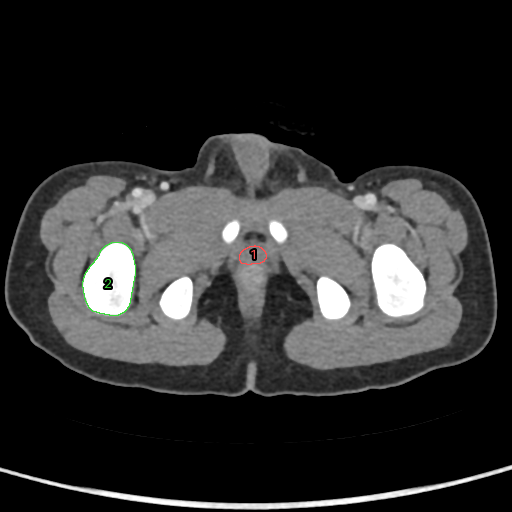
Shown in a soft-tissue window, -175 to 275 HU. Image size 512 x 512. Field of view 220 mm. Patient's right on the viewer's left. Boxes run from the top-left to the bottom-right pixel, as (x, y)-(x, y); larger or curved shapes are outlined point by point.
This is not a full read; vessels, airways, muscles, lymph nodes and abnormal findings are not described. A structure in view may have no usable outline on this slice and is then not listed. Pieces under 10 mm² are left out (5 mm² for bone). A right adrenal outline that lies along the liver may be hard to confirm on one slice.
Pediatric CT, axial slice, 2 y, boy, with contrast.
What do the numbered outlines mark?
1: prostate
2: right proximal femur
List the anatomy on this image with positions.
Right proximal femur: outline (111, 242) (126, 244) (131, 249) (135, 264) (135, 276) (129, 306) (118, 315) (92, 311) (85, 301) (82, 287) (85, 272) (100, 250)
Prostate: (239, 245)-(266, 264)
Rectum: (244, 267)-(259, 281)
Left proximal femur: outline (385, 243) (399, 246) (423, 277) (426, 285) (423, 298) (424, 305) (415, 314) (391, 317) (378, 306) (371, 272) (371, 260) (374, 249)
Other bones: outline (182, 277) (189, 278) (192, 283) (191, 304) (189, 311) (184, 317) (175, 319) (171, 318) (164, 313) (160, 306) (160, 300) (166, 289) (173, 282); (222, 221)-(239, 242); (269, 221)-(286, 241); outline (321, 277) (327, 277) (333, 280) (343, 289) (348, 297) (350, 304) (349, 307) (346, 313) (340, 318) (329, 319) (323, 315) (320, 309) (317, 294) (317, 282)
Skin surface: outline (230, 132) (255, 132) (289, 142) (344, 176) (355, 176) (385, 166) (407, 165) (442, 172) (463, 185) (483, 218) (495, 274) (496, 317) (485, 345) (463, 362) (399, 385) (323, 396) (184, 395) (113, 385) (74, 371) (37, 346) (16, 323) (1, 298) (2, 271) (20, 216) (36, 188) (55, 172) (87, 162) (126, 161) (157, 168) (179, 168) (189, 163) (209, 140)